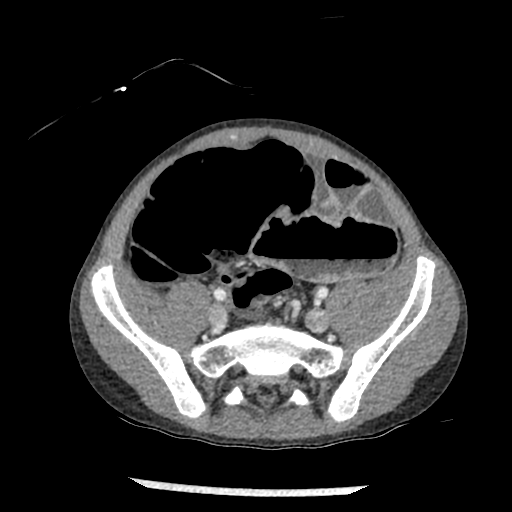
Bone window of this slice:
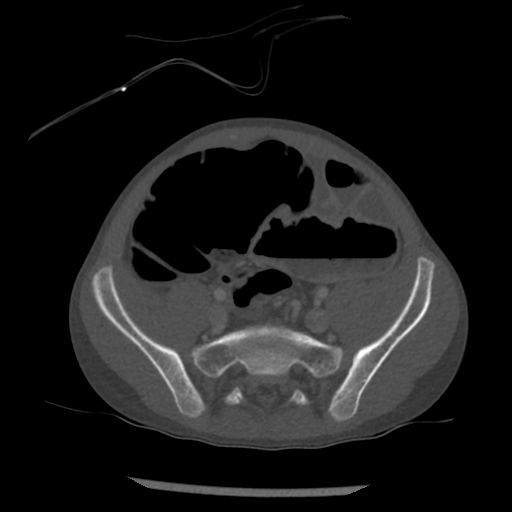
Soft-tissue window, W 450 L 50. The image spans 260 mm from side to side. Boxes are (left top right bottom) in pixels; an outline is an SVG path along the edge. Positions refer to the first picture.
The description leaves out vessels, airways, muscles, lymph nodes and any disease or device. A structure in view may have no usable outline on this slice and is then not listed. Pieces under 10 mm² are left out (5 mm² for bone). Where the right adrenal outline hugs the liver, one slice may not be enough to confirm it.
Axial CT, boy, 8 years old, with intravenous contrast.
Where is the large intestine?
Outline M267 138L292 143L313 167L316 188L311 208L297 216H290L280 209L275 211L260 228L246 256L232 265H218L198 277H183L161 287L135 279L128 266L130 228L138 206L155 177L173 160L194 150L211 145L246 147Z; outline M269 265L277 266L288 272L294 280V285L270 297L265 302L261 317L249 319L236 314L228 303L226 292L217 282L220 274L223 272L232 273L243 269L254 270Z.
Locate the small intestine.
Outline M305 149L356 166L380 188L395 212L400 237L399 254L388 270L373 277L312 282L298 279L280 265L250 258L258 235L275 213L294 219L306 215L313 208L318 193V173Z.
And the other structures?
- Skeleton: outline M109 265L112 267L119 298L133 322L146 335L179 354L186 373L205 406L198 416L190 417L179 411L169 388L152 363L100 310L92 291V277L100 268Z; outline M265 325L302 332L325 344L339 347L343 353L339 367L320 377L313 375L302 364L294 363L286 372L278 375H257L250 373L237 361L214 377L206 375L194 364L190 354L194 348L230 332Z; (225 387 242 404); (290 390 307 405); outline M420 256L431 260L435 265L427 311L382 362L362 392L356 412L347 419L337 421L328 408L336 390L347 375L353 355L362 346L383 334L399 315L410 294L417 259Z
- Outer skin contour: outline M243 118L307 124L355 149L400 189L454 269L467 308L463 354L444 391L430 406L403 425L371 437L313 448L260 449L215 445L162 433L134 421L105 401L86 377L72 342L70 302L80 269L109 211L129 183L175 144L206 126Z